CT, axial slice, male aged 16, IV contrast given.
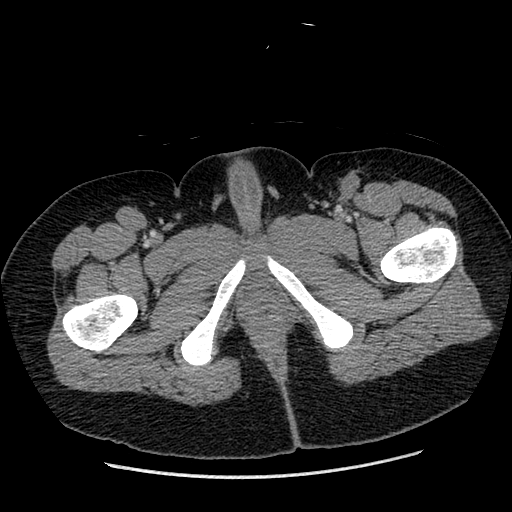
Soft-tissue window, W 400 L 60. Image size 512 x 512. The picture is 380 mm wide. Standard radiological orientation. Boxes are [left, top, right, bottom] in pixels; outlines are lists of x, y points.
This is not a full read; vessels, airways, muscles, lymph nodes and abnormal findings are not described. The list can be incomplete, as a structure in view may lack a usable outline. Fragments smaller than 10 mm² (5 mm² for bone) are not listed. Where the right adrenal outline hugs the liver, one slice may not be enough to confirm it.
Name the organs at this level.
Right proximal femur and left proximal femur.
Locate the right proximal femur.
Outline 110,295 123,295 131,298 137,308 135,316 106,348 93,350 79,345 65,329 62,322 63,317 67,312 78,306.
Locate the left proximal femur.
Outline 430,228 444,228 451,231 456,244 455,260 452,266 437,279 428,282 399,282 385,276 380,265 386,253 393,247.
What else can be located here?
Other bones: outline 240,261 244,264 243,274 216,322 210,358 204,364 193,365 182,355 182,343 209,313 220,284; outline 269,259 289,270 318,303 344,319 351,326 352,335 345,345 341,347 329,347 326,345 312,315 270,270 268,264
Skin surface: outline 259,146 277,148 305,164 329,154 370,148 396,148 424,154 460,171 485,196 510,231 510,293 491,354 468,397 438,419 388,439 331,449 300,449 266,459 202,460 151,455 74,431 53,411 32,379 18,349 2,297 1,270 19,238 57,198 84,182 134,170 153,170 178,178 209,156